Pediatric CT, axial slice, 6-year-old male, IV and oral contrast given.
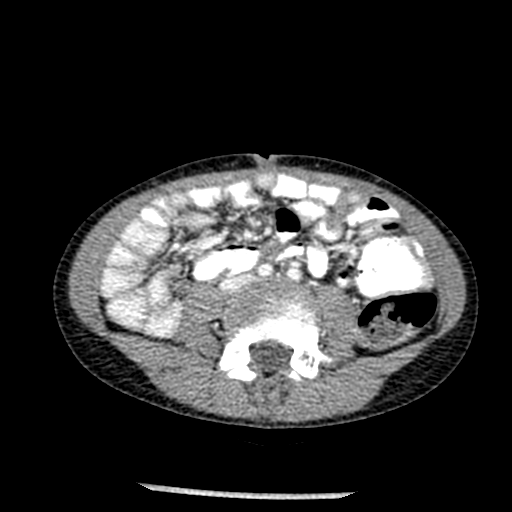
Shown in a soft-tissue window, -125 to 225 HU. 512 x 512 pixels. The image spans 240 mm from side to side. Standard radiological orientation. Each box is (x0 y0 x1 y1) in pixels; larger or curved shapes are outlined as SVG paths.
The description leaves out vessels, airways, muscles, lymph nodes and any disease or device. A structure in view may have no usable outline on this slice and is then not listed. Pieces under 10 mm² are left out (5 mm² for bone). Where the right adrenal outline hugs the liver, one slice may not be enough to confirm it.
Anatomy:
- Small intestine: outline M269 170L286 172L327 186L360 190L363 197L357 206L346 212L310 198L263 195L257 204L245 208H233L226 200L223 201L205 212L218 220L216 224L193 234L177 228L160 256L143 272L144 284L164 263L170 260L181 262V270L168 286L181 304L179 323L172 336L141 333L106 316L105 301L99 296L104 263L121 232L149 199L175 190L233 183Z; 29.2 cm²
- Large intestine: outline M374 193L385 198L406 221L425 252L433 276L434 286L428 291L437 297V311L424 330L405 341L369 349L354 339V319L369 297L340 287L334 281L337 269L362 251V238L354 227H348L340 239L325 246L329 263L322 279L309 273L302 255L264 261L240 273L213 280L199 281L193 276L194 262L208 250L233 241L258 243L267 239L277 208L296 202H312L342 216L355 210Z; 36.0 cm²
- Bones: outline M287 308L300 309L311 314L308 318L312 319V324L317 328V348L330 359L319 361L317 372L313 377H306L299 373V379L290 377L293 370L290 360L294 349L272 337L263 338L248 345L250 359L246 365L255 374L250 380L232 378L228 375V370L220 368L219 364L226 345L239 333L240 329L256 326L265 318L276 319L284 316L285 312L289 311Z
- Skin surface: outline M233 153L301 154L351 164L409 193L453 232L468 254L475 272L478 312L465 354L439 385L406 405L360 421L313 429H256L201 421L152 406L105 384L77 360L60 331L53 304L56 268L76 229L102 204L152 176L194 160Z